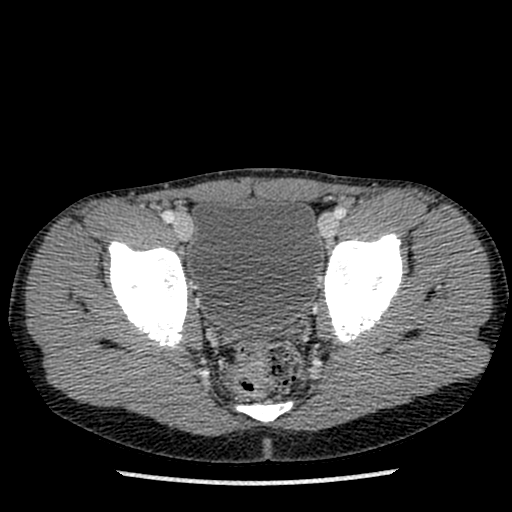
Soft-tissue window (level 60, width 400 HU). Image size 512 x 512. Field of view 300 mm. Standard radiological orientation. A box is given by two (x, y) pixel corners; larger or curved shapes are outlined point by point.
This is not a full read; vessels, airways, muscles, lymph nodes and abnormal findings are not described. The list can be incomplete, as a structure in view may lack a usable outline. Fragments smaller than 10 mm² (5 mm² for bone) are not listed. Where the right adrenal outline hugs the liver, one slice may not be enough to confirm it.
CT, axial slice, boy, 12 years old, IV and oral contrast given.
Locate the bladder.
Outline (245, 200) (309, 205) (323, 251) (319, 286) (307, 308) (277, 328) (252, 334) (223, 331) (213, 324) (200, 301) (186, 263) (186, 249) (195, 227) (192, 209) (198, 204) (229, 204).
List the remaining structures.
Rectum: outline (252, 335) (276, 336) (296, 346) (301, 359) (301, 372) (295, 387) (286, 395) (264, 402) (248, 401) (234, 396) (224, 386) (217, 366) (221, 351) (232, 340)
Bone: outline (114, 242) (135, 251) (164, 248) (179, 259) (185, 278) (187, 304) (180, 338) (176, 343) (162, 345) (150, 338) (129, 320) (122, 309) (110, 281) (110, 246); outline (287, 402) (289, 402) (291, 406) (286, 411) (270, 421) (262, 421) (238, 409) (239, 406) (250, 406) (255, 404) (265, 406) (271, 404) (284, 404); outline (390, 234) (399, 241) (402, 269) (399, 285) (379, 319) (353, 339) (343, 341) (334, 329) (325, 300) (324, 283) (332, 253) (345, 241) (374, 242)
Body surface (skin): outline (238, 168) (297, 168) (342, 176) (416, 182) (446, 195) (484, 226) (501, 257) (510, 282) (510, 297) (487, 364) (465, 402) (450, 418) (407, 441) (350, 459) (305, 465) (210, 467) (167, 461) (123, 449) (71, 426) (53, 411) (26, 368) (10, 325) (12, 283) (30, 241) (62, 210) (91, 194)